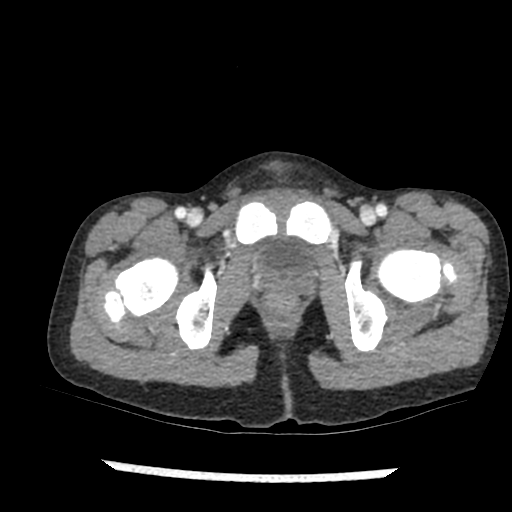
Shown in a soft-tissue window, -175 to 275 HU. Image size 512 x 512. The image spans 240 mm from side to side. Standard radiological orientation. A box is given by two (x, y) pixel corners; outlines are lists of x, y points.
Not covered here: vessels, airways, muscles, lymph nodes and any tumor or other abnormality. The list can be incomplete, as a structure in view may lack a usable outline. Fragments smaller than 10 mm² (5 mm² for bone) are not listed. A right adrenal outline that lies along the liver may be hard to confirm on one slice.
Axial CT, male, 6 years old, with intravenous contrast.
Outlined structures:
Urinary bladder: (255, 235)-(314, 274)
Rectum: (263, 289)-(300, 321)
Prostate: (260, 270)-(317, 294)
Right proximal femur: outline (153, 256) (163, 257) (176, 265) (179, 278) (175, 289) (163, 304) (149, 313) (136, 317) (126, 311) (119, 322) (112, 323) (103, 308) (105, 293) (116, 286) (116, 279) (120, 273)
Left proximal femur: outline (397, 249) (419, 249) (432, 252) (448, 262) (455, 270) (458, 278) (455, 282) (441, 287) (424, 299) (414, 302) (402, 299) (382, 285) (377, 273) (383, 257)
Other bones: (176, 269)-(216, 349); (236, 202)-(277, 244); (286, 201)-(331, 244); outline (356, 261) (361, 263) (359, 277) (362, 288) (365, 291) (370, 291) (380, 299) (387, 316) (379, 341) (372, 350) (367, 351) (359, 350) (352, 341) (345, 291) (347, 275) (352, 263)
Skin surface: outline (272, 151) (313, 158) (367, 186) (454, 191) (473, 198) (487, 209) (510, 251) (510, 301) (487, 362) (470, 388) (428, 405) (349, 425) (288, 423) (249, 428) (145, 411) (74, 385) (58, 372) (48, 350) (48, 323) (68, 249) (85, 219) (116, 198) (139, 192) (191, 190) (241, 160)